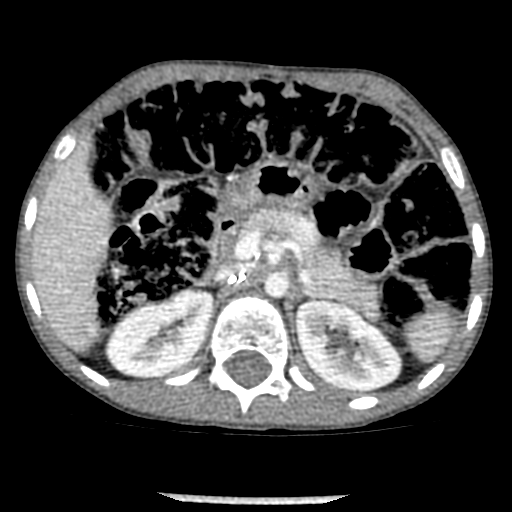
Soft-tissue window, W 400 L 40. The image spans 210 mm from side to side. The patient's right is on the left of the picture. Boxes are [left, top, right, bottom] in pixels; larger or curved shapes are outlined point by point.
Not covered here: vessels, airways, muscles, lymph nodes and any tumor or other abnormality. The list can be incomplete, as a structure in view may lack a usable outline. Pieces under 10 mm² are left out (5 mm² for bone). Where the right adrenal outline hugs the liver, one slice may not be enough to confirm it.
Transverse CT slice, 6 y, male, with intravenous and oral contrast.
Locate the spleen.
Outline 432,312 444,312 450,314 453,317 455,328 453,335 444,350 434,360 428,363 421,363 414,357 406,345 404,330 414,319.
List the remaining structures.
- Spinal canal: outline 244,351 255,352 259,354 267,361 269,365 269,371 266,377 257,384 244,385 239,383 233,378 228,368 229,362 232,357
- Liver: outline 90,136 93,140 87,157 88,172 107,200 111,217 91,282 88,346 84,351 76,351 58,336 45,313 35,282 33,242 38,214 54,176 79,143
- Stomach: outline 270,160 287,162 310,176 317,188 315,198 302,207 269,207 253,202 246,193 245,178 256,166
- Pancreas: outline 257,209 289,210 308,218 320,239 332,248 338,259 374,284 380,307 378,320 372,323 340,301 306,295 299,282 302,250 291,236 257,230 239,237 244,220
- Duodenum: outline 230,185 236,185 252,205 241,220 239,229 229,253 225,257 218,259 215,257 218,244 218,218 222,206 224,192
- Small intestine: outline 328,184 361,192 370,199 393,250 393,260 383,274 370,279 345,262 323,239 308,216
- Large intestine: outline 194,77 300,80 368,97 397,115 435,155 463,208 473,254 473,282 465,311 459,314 446,309 424,311 414,315 401,328 388,322 382,314 379,286 393,264 395,252 373,198 361,189 330,181 298,163 271,156 219,179 210,276 196,286 131,308 102,340 94,339 90,333 91,299 114,215 112,202 91,169 96,134 114,111 144,90 167,81
- Left adrenal gland: [295, 287, 304, 301]
- Right kidney: outline 186,289 204,290 213,299 204,337 190,360 158,377 135,377 117,370 105,353 115,325 132,310 156,304
- Left kidney: outline 308,301 341,304 377,327 400,357 397,377 375,389 349,391 318,376 302,353 296,330 297,309
- Skeleton: [25, 198, 36, 229]; [26, 283, 40, 315]; [55, 136, 75, 158]; [81, 366, 108, 386]; [166, 369, 197, 385]; outline 246,297 265,300 280,316 287,341 283,377 290,387 285,400 278,393 261,393 243,411 238,397 228,389 221,389 210,380 210,376 216,365 211,344 218,318 232,301 with a hole 245,348 258,350 272,365 269,376 249,389 235,383 221,369 223,360 238,349; [290, 366, 313, 390]; [349, 396, 377, 409]; [418, 364, 443, 388]; [442, 148, 463, 187]; [467, 295, 481, 329]; [472, 224, 484, 256]
- Outer skin contour: outline 179,59 370,70 404,87 449,135 465,162 483,209 493,282 487,318 473,351 458,373 436,394 389,419 332,433 244,432 164,423 129,415 80,387 46,355 22,309 15,277 17,223 30,181 58,133 111,85 148,64